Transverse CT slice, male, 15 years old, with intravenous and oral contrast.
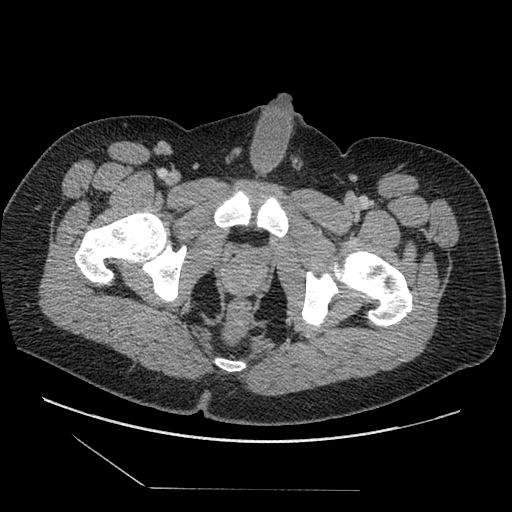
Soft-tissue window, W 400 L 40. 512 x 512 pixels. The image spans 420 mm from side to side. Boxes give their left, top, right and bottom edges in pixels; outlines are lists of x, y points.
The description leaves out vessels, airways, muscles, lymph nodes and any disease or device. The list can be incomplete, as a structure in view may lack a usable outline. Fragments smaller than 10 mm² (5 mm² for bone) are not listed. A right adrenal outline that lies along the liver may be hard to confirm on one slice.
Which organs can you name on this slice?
Rectum, prostate gland, upper right femur and upper left femur.
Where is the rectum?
Outline (234, 298) (250, 300) (252, 303) (252, 312) (249, 326) (241, 342) (236, 346) (228, 346) (222, 342) (220, 335) (228, 312) (229, 303); area 7.7 cm².
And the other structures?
Prostate gland: outline (245, 248) (253, 249) (260, 254) (265, 263) (267, 273) (263, 283) (254, 293) (242, 296) (230, 293) (226, 289) (223, 280) (223, 271) (226, 263) (236, 253); area 11.1 cm²
Upper right femur: outline (135, 213) (151, 214) (163, 224) (165, 238) (160, 250) (148, 259) (105, 257) (103, 264) (113, 277) (107, 282) (88, 278) (75, 260) (84, 236) (90, 230); area 25.2 cm²
Upper left femur: outline (355, 252) (367, 252) (378, 256) (404, 277) (411, 294) (412, 306) (410, 311) (397, 322) (390, 325) (379, 325) (371, 321) (368, 317) (369, 311) (377, 309) (381, 303) (375, 297) (350, 286) (342, 278) (340, 262) (347, 255); area 21.9 cm²
Remaining bones: outline (168, 245) (173, 252) (177, 252) (183, 246) (186, 248) (186, 254) (182, 262) (178, 279) (178, 293) (172, 300) (165, 300) (155, 292) (152, 278) (143, 269) (143, 265) (146, 262) (151, 261) (156, 255) (158, 256) (161, 254); outline (215, 358) (220, 358) (232, 362) (242, 362) (244, 364) (244, 367) (239, 370) (229, 371) (218, 366) (213, 361); outline (238, 192) (242, 192) (248, 199) (248, 205) (250, 209) (250, 216) (248, 222) (246, 224) (237, 223) (225, 227) (217, 225) (214, 220) (214, 215) (217, 209); outline (270, 198) (275, 199) (287, 218) (288, 228) (287, 231) (281, 237) (257, 224) (258, 212) (266, 201); outline (308, 272) (311, 272) (313, 276) (318, 280) (324, 274) (328, 274) (337, 288) (337, 292) (333, 294) (327, 304) (327, 313) (322, 322) (318, 325) (308, 323) (301, 314) (305, 299) (306, 274); left=334, top=267, right=335, bottom=271; left=336, top=271, right=340, bottom=277
Body surface (skin): outline (281, 95) (291, 100) (308, 124) (341, 148) (376, 136) (414, 142) (451, 156) (473, 175) (491, 211) (505, 285) (501, 326) (491, 352) (483, 361) (376, 409) (304, 425) (258, 427) (222, 423) (197, 413) (168, 413) (133, 403) (30, 355) (18, 346) (1, 289) (1, 220) (14, 191) (52, 143) (78, 126) (116, 116) (157, 116) (193, 128) (241, 114)